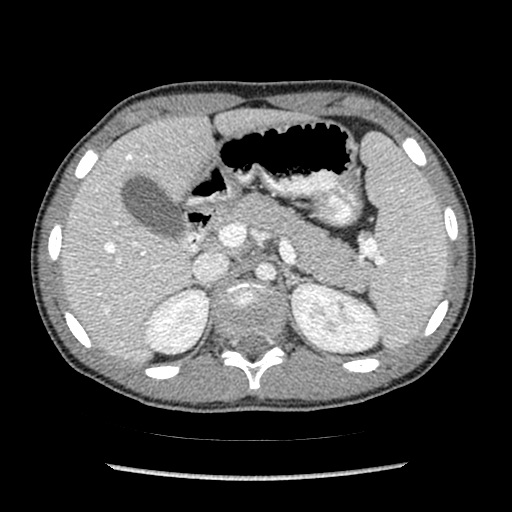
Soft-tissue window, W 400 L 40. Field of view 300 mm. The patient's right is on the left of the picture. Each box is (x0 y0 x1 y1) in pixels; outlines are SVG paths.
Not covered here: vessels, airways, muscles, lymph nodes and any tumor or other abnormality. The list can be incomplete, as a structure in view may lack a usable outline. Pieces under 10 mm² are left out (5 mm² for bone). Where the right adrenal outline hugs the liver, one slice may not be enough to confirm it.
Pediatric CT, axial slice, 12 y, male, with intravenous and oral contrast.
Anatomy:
Spinal canal: outline M252 332L264 335L268 343L266 349L262 353L257 355H247L243 353L238 346L239 338L243 334Z. Liver: outline M238 108L278 109L319 119L249 129L227 136L214 129L215 152L179 201L158 181L141 172L122 183L118 191L122 208L150 235L183 248L191 261L192 279L189 286L160 301L144 319L141 334L145 346L153 353L149 361L126 359L102 350L82 327L68 301L63 282L62 243L78 189L104 152L126 133L173 117L207 116L213 124L216 114Z; 78.8 cm². The gallbladder is at outline M140 174L159 185L179 207L185 221V227L177 240L169 241L150 233L123 206L120 199L122 186L131 177Z; 9.5 cm². Spleen at outline M370 130L389 137L424 177L439 205L446 237V271L441 299L422 330L395 350L381 342L382 320L368 295L372 269L386 262L374 233L379 210L368 199L364 187V174L369 166L360 158L362 137Z; 43.3 cm². Stomach at outline M322 120H332L347 128L357 144L356 162L362 177L364 206L360 218L351 227L332 228L319 224L268 191L258 177L244 186L241 196L235 200L200 208L186 209L182 206L183 199L214 157L218 140L251 130Z; 43.1 cm². The pancreas is at outline M252 192H260L290 207L306 220L342 239L370 262L373 265L367 290L363 293L349 291L327 285L313 274L304 273L298 267L294 244L286 235L241 222L234 215V209Z; 19.0 cm². Duodenum at outline M218 205L224 206L228 209L230 215L229 219L215 227L203 239L200 250L195 255L190 256L185 248L179 243L187 226L184 213L189 210H199Z; 4.8 cm². Left adrenal gland: outline M286 270L290 272H296L300 278L305 276H311L313 278V281H301L288 290L286 286V277L283 274Z; 1.0 cm². Right kidney: outline M191 289L204 292L208 299L207 320L201 335L189 349L178 354L170 355L152 349L144 338L143 327L146 320L166 299Z; 10.9 cm². Left kidney at outline M302 283L339 290L372 308L381 321L379 341L368 349L349 353L326 351L311 342L300 329L291 306L292 292Z; 16.3 cm². Bones: outline M56 225L59 226L62 237L59 253L57 257L53 259L49 253L48 241L50 234Z; outline M67 312L77 320L87 335L90 341L89 347L85 346L80 342L70 330L65 317Z; outline M89 150H91L97 156V159L83 177H78L75 174L76 168L80 160Z; outline M168 365L176 366L178 368L177 373L169 378H153L149 376L145 371L148 368Z; outline M236 283H249L256 287L266 286L275 294L281 308V331L276 342H267L255 329L245 331L237 341L229 342L223 337L219 330V296L226 287Z; outline M275 347L283 352V354L280 356L282 360L281 362L271 365L264 370L259 378V387L257 388H251L249 383L250 381L246 373L240 367L226 365L224 362L226 358L222 356L227 351L237 352L246 361L253 364L259 361L267 352Z; outline M368 358H373L377 360L378 364L374 369L367 372L350 371L343 365L350 361Z; outline M408 138L413 139L423 152L425 157L424 164H417L406 153L403 147V143Z; outline M444 301L447 302V309L442 320L431 333L426 335L425 329L432 314L436 308Z; outline M447 208H449L453 212L456 219L457 235L454 239H452L449 236L445 227L444 213Z. The skin surface is at outline M324 79L358 82L393 101L441 151L465 196L475 239L473 290L457 333L433 366L402 387L352 405L313 411L223 413H194L146 405L73 368L53 343L40 317L30 268L32 234L40 204L53 175L70 150L119 102L157 86L195 80L274 82Z.